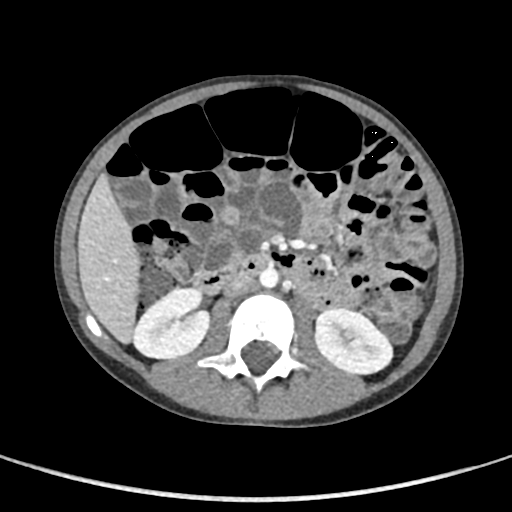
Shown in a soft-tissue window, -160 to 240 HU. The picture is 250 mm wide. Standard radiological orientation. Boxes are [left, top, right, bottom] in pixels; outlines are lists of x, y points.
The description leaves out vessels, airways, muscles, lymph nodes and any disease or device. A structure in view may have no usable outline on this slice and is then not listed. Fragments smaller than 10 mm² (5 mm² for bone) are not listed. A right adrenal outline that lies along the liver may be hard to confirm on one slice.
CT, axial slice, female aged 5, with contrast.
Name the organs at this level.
Spinal canal, liver, duodenum, small intestine, large intestine, right kidney and left kidney.
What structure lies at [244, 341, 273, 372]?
Spinal canal.
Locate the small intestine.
Outline 122,142 127,144 146,169 169,174 174,178 179,197 179,212 174,222 165,215 155,214 128,226 116,203 104,170 106,162; outline 394,152 412,159 424,184 424,199 430,219 429,238 435,246 436,258 422,289 409,276 398,273 385,282 367,281 359,285 354,291 356,306 353,309 338,306 318,309 293,288 292,282 267,253 255,252 220,267 202,270 204,255 218,227 218,212 212,202 227,193 226,183 218,169 230,155 283,159 303,172 333,173 339,184 348,188 356,181 367,183 384,174 390,168 388,158; 67.4 cm².
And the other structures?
- Liver: outline 102,174 126,224 137,260 133,326 126,343 116,338 95,315 80,278 80,225 88,198; 16.2 cm²
- Duodenum: outline 254,254 266,255 270,260 256,276 244,274 230,275 224,281 220,289 215,293 205,292 195,286 194,283 200,275 206,272 218,270 232,262 247,258; 3.1 cm²
- Large intestine: outline 264,84 282,84 294,91 312,89 322,92 346,104 364,123 387,130 399,141 386,157 388,168 369,181 356,178 344,186 334,171 304,171 285,157 229,152 215,170 225,184 225,193 209,202 216,211 216,228 195,275 189,282 163,294 139,312 136,305 139,258 130,230 137,223 155,216 163,216 175,224 180,216 181,200 176,178 165,171 146,167 129,145 128,134 139,123 177,106 200,102 220,92; outline 400,275 415,283 415,292 421,298 424,307 421,314 413,322 408,341 397,344 393,343 383,333 376,316 358,304 356,292 369,283 385,285; 65.7 cm²
- Right kidney: outline 183,288 199,290 201,300 192,309 176,315 172,321 183,321 196,312 205,311 209,314 209,324 205,333 191,350 175,357 158,358 142,353 133,341 133,334 140,319 159,299; 8.9 cm²
- Left kidney: outline 331,308 346,309 363,316 385,337 391,346 392,355 382,368 366,374 351,373 334,365 321,354 314,338 316,323 318,316; 9.0 cm²
- Bones: [86, 316, 101, 335]; outline 261,294 281,300 288,307 293,320 288,354 302,366 291,368 284,377 276,375 266,380 258,389 254,379 264,375 282,355 282,350 267,339 254,338 240,349 240,357 249,372 248,376 238,372 228,377 215,367 200,366 198,362 218,356 228,349 231,321 236,311 245,300
- Skin surface: outline 224,77 300,77 363,96 380,105 405,127 427,154 447,187 457,214 463,250 463,281 457,315 445,345 423,377 404,394 378,409 346,421 305,428 230,425 184,417 148,401 110,375 83,347 66,318 55,281 54,235 60,206 77,170 107,134 152,102 187,86